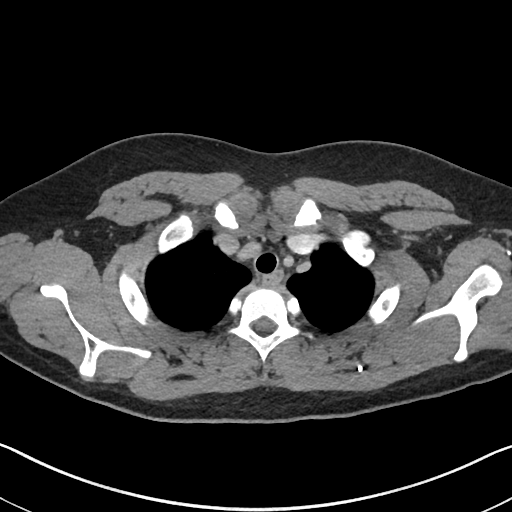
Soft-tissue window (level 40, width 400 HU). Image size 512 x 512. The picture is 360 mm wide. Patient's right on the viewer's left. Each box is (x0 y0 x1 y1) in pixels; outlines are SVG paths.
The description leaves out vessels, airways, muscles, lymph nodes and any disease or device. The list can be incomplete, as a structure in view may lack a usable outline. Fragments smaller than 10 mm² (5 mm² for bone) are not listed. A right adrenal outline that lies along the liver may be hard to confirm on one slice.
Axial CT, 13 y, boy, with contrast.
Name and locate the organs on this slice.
Vertebral canal: (254 316 275 336)
Right lung: outline M203 234L227 258L246 268L251 277L236 291L225 312L214 323L203 329H181L156 314L146 290V273L159 256Z; area 32.7 cm²
Left lung: outline M325 244L338 248L366 270L373 281L367 308L352 323L336 331L315 325L306 316L298 298L288 287V281L295 274H303L312 267V255Z; area 23.9 cm²
Thymus: (266 229 282 243)
Esophagus: (262 268 284 286); area 1.5 cm²
Bone: outline M43 285H59L65 290L69 309L74 319L94 337L113 346L121 348L129 347L148 351L150 353L149 356L143 357L131 351L122 349H104L98 354L96 358L95 370L93 374L91 376L82 374L80 372V366L86 351L84 339L72 321L63 303L56 297L45 296L40 291V288Z; outline M123 274H125L136 284L145 301L147 313L144 319V323L138 321L130 313L122 299L119 283L120 278Z; (159 216 192 251); (215 203 237 228); outline M259 289L272 290L281 297L286 309L287 323L298 331L295 335L284 339L274 346L264 359H262L260 353L249 341L231 331L239 326L242 316L241 306L234 312L231 310L232 301L235 298L243 305L246 298L252 292Z with a hole M261 315L268 316L278 325V328L265 338L258 336L248 327V324L252 320Z; (288 298 298 313); (294 199 320 225); outline M344 240L361 244L366 250L370 249L373 252L372 260L366 265H362L359 263L347 252L344 246Z; outline M395 286H397L399 292L397 303L386 318L380 322H376L370 314L372 306L385 290Z; outline M485 265L497 273L501 280V285L494 294L484 295L476 302L475 311L477 320L467 336L465 344L466 356L463 359L456 360L454 356L460 347V324L456 315L453 313H444L420 321L417 320L423 315L447 305L456 291L472 273L479 267Z
Body surface (skin): outline M158 132L205 136L261 152H286L350 140L391 142L427 152L511 186V373L438 397L350 417L300 419L285 423H171L130 415L90 401L1 357V198L108 144Z